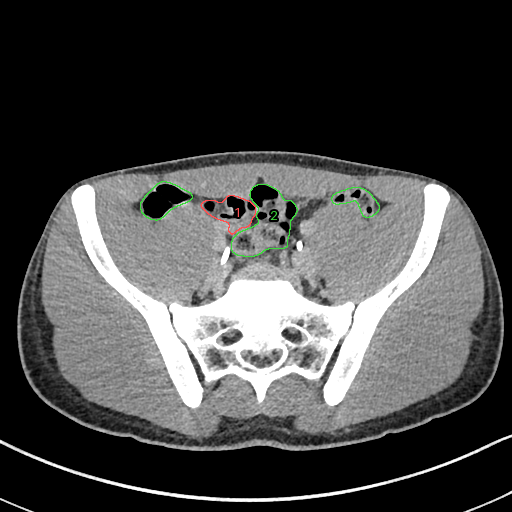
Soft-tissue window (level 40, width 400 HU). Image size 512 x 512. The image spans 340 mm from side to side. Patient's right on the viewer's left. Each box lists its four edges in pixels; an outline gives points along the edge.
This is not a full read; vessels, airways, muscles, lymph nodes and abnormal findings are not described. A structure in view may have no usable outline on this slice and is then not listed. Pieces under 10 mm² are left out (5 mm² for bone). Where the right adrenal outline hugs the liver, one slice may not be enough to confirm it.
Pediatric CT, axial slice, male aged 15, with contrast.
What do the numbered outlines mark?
1: small intestine
2: large intestine
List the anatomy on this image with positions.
- Small intestine: outline (228, 195) (234, 195) (248, 200) (255, 206) (255, 214) (250, 224) (246, 227) (240, 228) (232, 234) (228, 231) (229, 225) (227, 222) (211, 216) (200, 205) (205, 200) (215, 200) (221, 202)
- Large intestine: left=140, top=181, right=192, bottom=220; outline (257, 184) (267, 184) (278, 190) (285, 200) (291, 200) (295, 204) (297, 211) (290, 221) (286, 247) (269, 248) (254, 256) (237, 255) (231, 250) (232, 238) (238, 232) (258, 222) (256, 217) (258, 208) (249, 195) (252, 187); outline (351, 187) (360, 187) (368, 191) (378, 203) (378, 211) (372, 216) (365, 217) (362, 215) (358, 204) (354, 200) (339, 204) (335, 204) (332, 202) (331, 197) (333, 194)
- Bones: outline (86, 184) (94, 190) (96, 219) (115, 266) (132, 285) (168, 309) (174, 302) (185, 307) (209, 304) (223, 296) (234, 280) (279, 279) (288, 281) (304, 298) (323, 306) (352, 302) (352, 317) (360, 302) (392, 281) (407, 263) (423, 222) (423, 189) (429, 184) (438, 185) (450, 198) (428, 264) (383, 313) (360, 366) (338, 403) (331, 406) (326, 402) (324, 386) (347, 332) (338, 340) (319, 377) (309, 379) (296, 372) (287, 373) (269, 384) (260, 402) (252, 384) (234, 373) (207, 381) (198, 360) (178, 335) (203, 390) (199, 405) (192, 408) (184, 403) (176, 389) (145, 318) (105, 280) (84, 247) (71, 195) with a hole (290, 325) (302, 331) (307, 340) (292, 343) (284, 339) (280, 333) with a hole (235, 328) (243, 334) (238, 342) (224, 347) (216, 342) (222, 332) with a hole (262, 347) (265, 350) (281, 348) (281, 358) (268, 368) (258, 369) (240, 355) (243, 349) (258, 352)
- Skin surface: outline (246, 150) (302, 152) (403, 170) (442, 182) (462, 198) (491, 254) (503, 304) (503, 340) (497, 368) (489, 385) (474, 401) (413, 429) (344, 447) (293, 451) (258, 445) (223, 451) (184, 451) (89, 429) (61, 414) (37, 395) (20, 360) (18, 304) (32, 254) (61, 197) (78, 182) (106, 172) (204, 154)